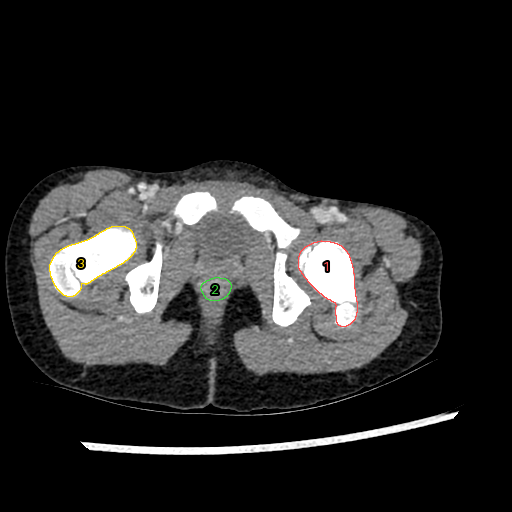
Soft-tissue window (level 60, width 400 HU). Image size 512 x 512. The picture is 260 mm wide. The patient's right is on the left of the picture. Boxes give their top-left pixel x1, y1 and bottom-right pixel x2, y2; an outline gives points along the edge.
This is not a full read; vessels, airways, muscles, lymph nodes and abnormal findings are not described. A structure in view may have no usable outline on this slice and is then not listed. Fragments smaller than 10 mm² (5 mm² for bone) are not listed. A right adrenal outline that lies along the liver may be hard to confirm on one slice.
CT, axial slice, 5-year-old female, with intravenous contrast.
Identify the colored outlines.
1: left proximal femur
2: rectum
3: right proximal femur
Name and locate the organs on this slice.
Right proximal femur: outline [111, 226, 125, 226, 132, 231, 136, 241, 133, 254, 123, 263, 90, 282, 82, 283, 80, 290, 75, 295, 63, 295, 54, 285, 49, 271, 49, 264, 55, 253]
Uterus and cervix: x1=192 y1=252 x2=241 y2=283
Urinary bladder: x1=197 y1=207 x2=255 y2=257
Rectum: x1=200 y1=277 x2=231 y2=300
Left proximal femur: outline [321, 240, 341, 245, 349, 254, 352, 263, 357, 312, 355, 319, 346, 326, 340, 326, 336, 322, 335, 303, 319, 293, 298, 268, 300, 251, 305, 246]
Other bones: outline [157, 244, 161, 246, 162, 256, 162, 265, 157, 293, 158, 296, 156, 303, 151, 310, 148, 312, 139, 313, 136, 311, 130, 301, 129, 285, 125, 278, 126, 275, 134, 268, 152, 260]; x1=174 y1=192 x2=216 y2=224; outline [245, 196, 261, 198, 269, 203, 276, 213, 290, 227, 298, 229, 299, 233, 287, 246, 279, 247, 276, 235, 271, 230, 259, 231, 255, 229, 243, 214, 232, 209, 234, 203]; outline [279, 252, 286, 255, 284, 263, 285, 273, 309, 297, 310, 302, 296, 319, 286, 326, 281, 326, 272, 319, 274, 299, 273, 275, 276, 255]
Outer skin contour: outline [218, 160, 256, 166, 307, 194, 394, 208, 426, 223, 436, 235, 442, 253, 441, 332, 430, 355, 399, 375, 351, 397, 295, 411, 174, 409, 108, 401, 71, 391, 48, 378, 29, 358, 16, 336, 2, 272, 10, 226, 26, 195, 47, 176, 71, 167, 116, 166, 165, 172]